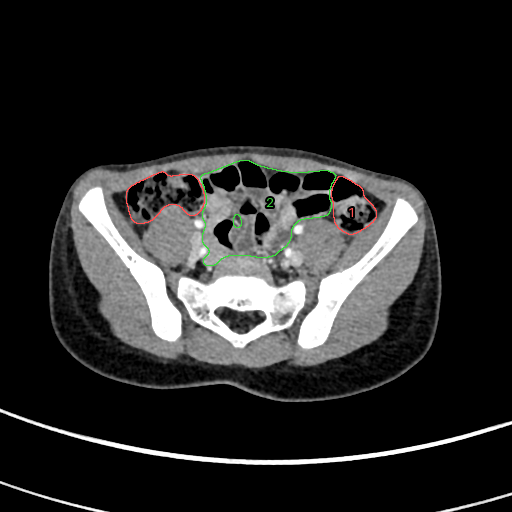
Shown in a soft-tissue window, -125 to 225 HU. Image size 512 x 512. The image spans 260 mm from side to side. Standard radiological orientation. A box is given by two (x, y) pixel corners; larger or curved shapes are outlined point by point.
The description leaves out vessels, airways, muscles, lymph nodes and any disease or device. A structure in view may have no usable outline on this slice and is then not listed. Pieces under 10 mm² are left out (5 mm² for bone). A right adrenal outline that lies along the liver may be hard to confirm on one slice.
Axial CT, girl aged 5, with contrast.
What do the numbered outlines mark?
1: large intestine
2: small intestine
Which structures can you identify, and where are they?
Small intestine at outline (239, 160) (289, 172) (333, 172) (336, 175) (329, 190) (331, 208) (327, 215) (299, 220) (291, 230) (287, 245) (275, 255) (229, 255) (214, 265) (205, 265) (203, 258) (209, 251) (202, 242) (205, 226) (202, 211) (206, 196) (200, 176). Large intestine: outline (161, 171) (171, 176) (179, 174) (194, 175) (201, 184) (204, 193) (204, 203) (201, 210) (195, 215) (189, 215) (178, 205) (169, 204) (152, 220) (144, 223) (134, 222) (130, 217) (126, 203) (127, 189) (136, 182); (331, 176)-(376, 234). The bones are at outline (97, 187) (101, 189) (109, 218) (123, 240) (140, 257) (158, 267) (163, 274) (166, 295) (180, 314) (180, 334) (172, 341) (156, 334) (152, 327) (149, 306) (140, 285) (108, 241) (79, 209) (79, 204) (87, 192); outline (225, 276) (259, 278) (276, 289) (300, 281) (305, 288) (303, 305) (289, 325) (260, 335) (241, 347) (235, 346) (217, 332) (194, 320) (178, 296) (181, 278) (208, 286) with a hole (222, 305) (241, 310) (260, 309) (267, 318) (248, 333) (236, 334) (213, 314) (213, 310); outline (398, 199) (410, 205) (417, 220) (346, 296) (325, 340) (314, 347) (302, 347) (298, 342) (300, 328) (307, 315) (318, 303) (321, 281) (351, 267) (374, 246) (386, 228). The skin surface is at outline (217, 146) (274, 146) (305, 150) (396, 176) (417, 188) (427, 202) (435, 225) (442, 293) (435, 336) (425, 355) (414, 366) (394, 380) (358, 395) (329, 401) (286, 403) (224, 385) (185, 389) (129, 385) (88, 369) (68, 353) (58, 340) (50, 320) (48, 267) (56, 219) (72, 184) (96, 166) (142, 162).